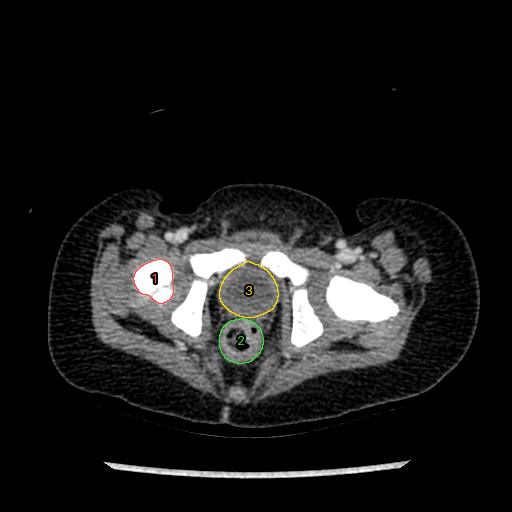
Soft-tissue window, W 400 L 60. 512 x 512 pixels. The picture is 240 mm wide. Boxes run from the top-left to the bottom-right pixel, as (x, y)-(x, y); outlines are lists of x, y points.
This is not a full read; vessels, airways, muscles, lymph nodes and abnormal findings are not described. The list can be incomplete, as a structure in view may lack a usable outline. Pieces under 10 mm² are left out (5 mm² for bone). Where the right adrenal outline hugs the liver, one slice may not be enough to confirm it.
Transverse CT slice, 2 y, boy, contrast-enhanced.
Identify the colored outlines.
1: right femoral head
2: rectum
3: urinary bladder
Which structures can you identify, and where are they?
[{"structure": "urinary bladder", "location": ["outline (246, 261) (258, 264) (266, 269) (273, 277) (278, 291) (277, 301) (273, 308) (254, 317) (236, 315) (229, 311) (219, 298) (220, 286) (225, 276) (233, 268)"], "area": "about 5.6 cm² on this slice"},
{"structure": "rectum", "location": ["(219, 318)-(263, 363)"], "area": "about 3.6 cm² on this slice"},
{"structure": "right femoral head", "location": ["(133, 259)-(173, 303)"], "area": "about 3.0 cm² on this slice"},
{"structure": "left proximal femur", "location": ["(326, 275)-(398, 321)"], "area": "about 5.0 cm² on this slice"},
{"structure": "other bones", "location": ["outline (195, 280) (204, 281) (207, 285) (201, 310) (201, 329) (198, 335) (192, 336) (177, 327) (172, 322) (172, 313) (183, 303)", "(190, 248)-(244, 278)", "outline (270, 251) (278, 251) (283, 253) (291, 262) (305, 269) (307, 271) (305, 280) (298, 285) (294, 285) (292, 280) (288, 276) (280, 277) (276, 275) (267, 266) (262, 265) (262, 258)", "(291, 289)-(323, 347)"]},
{"structure": "outer skin contour", "location": ["outline (241, 182) (272, 183) (303, 191) (322, 201) (346, 221) (351, 220) (367, 200) (384, 196) (425, 202) (449, 216) (469, 244) (480, 293) (475, 332) (456, 366) (435, 386) (414, 397) (332, 419) (269, 429) (188, 422) (145, 411) (69, 383) (50, 355) (47, 306) (56, 255) (74, 223) (105, 198) (127, 189) (149, 190) (169, 208) (183, 211) (198, 205) (217, 190)"]}]